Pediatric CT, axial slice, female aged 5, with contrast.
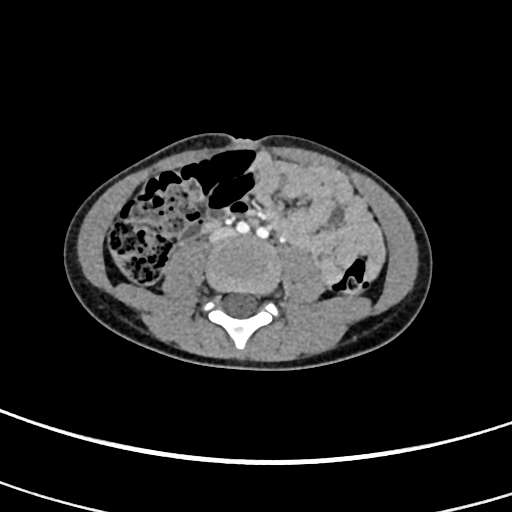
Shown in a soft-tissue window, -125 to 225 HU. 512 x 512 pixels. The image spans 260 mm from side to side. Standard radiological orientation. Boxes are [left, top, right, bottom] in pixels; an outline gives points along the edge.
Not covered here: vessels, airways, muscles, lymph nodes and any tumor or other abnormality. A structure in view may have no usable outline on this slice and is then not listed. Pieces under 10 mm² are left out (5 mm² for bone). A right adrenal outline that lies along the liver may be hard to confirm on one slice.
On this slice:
[{"structure": "small intestine", "location": ["outline 224,149 261,150 285,160 320,164 346,172 385,242 385,261 378,274 373,279 366,277 369,256 358,253 337,279 326,283 314,255 279,234 254,198 251,205 257,212 258,225 250,226 243,217 232,214 217,229 198,239 183,241 186,229 202,216 218,183 210,156 with a hole 277,190 289,197 306,194 312,203 306,208 282,212 271,199"]},
{"structure": "large intestine", "location": ["outline 200,160 210,163 216,178 202,213 183,231 162,276 151,285 137,285 123,274 110,254 106,242 110,226 121,208 148,178", "outline 359,255 367,256 365,262 364,277 369,281 369,287 363,293 357,295 339,294 332,291 330,289 330,286 341,278 345,270"]},
{"structure": "bones", "location": ["outline 269,304 272,304 274,306 277,312 276,314 271,313 271,320 268,323 256,328 247,338 242,348 236,346 232,337 222,325 213,322 208,316 210,312 219,310 227,316 234,319 248,319 255,316 261,311 266,312 267,310 265,308"]},
{"structure": "skin surface", "location": ["outline 210,133 243,140 271,135 312,140 348,156 391,185 419,217 431,249 429,288 412,322 391,341 356,357 317,367 276,371 229,369 182,361 133,343 98,322 76,297 64,266 64,243 74,214 93,191 127,167 178,140"]}]